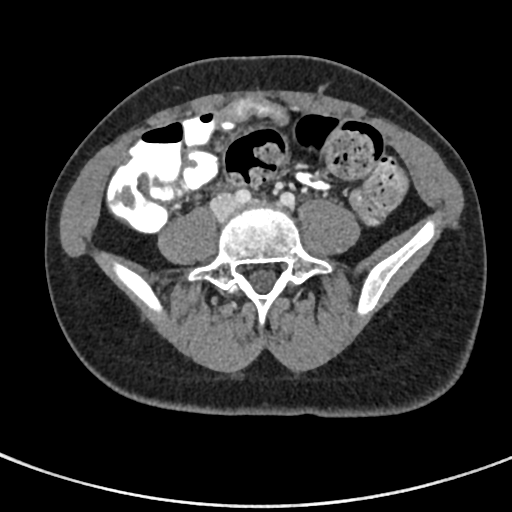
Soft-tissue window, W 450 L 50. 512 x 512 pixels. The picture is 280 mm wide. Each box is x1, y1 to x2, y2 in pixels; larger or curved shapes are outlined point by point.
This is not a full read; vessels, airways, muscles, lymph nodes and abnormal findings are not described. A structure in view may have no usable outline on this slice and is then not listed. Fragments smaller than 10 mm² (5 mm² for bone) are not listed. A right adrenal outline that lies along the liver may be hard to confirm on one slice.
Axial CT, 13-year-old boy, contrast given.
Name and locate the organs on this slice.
Small intestine: outline [245, 95, 269, 98, 284, 105, 291, 111, 289, 123, 284, 126, 271, 122, 255, 123, 229, 134, 219, 151, 217, 175, 171, 205, 165, 205, 142, 190, 144, 180, 168, 184, 181, 176, 184, 118, 222, 107]
Large intestine: outline [174, 120, 181, 121, 184, 132, 179, 176, 165, 183, 150, 178, 144, 178, 140, 183, 144, 195, 165, 207, 167, 221, 154, 233, 140, 233, 109, 213, 105, 202, 106, 188, 118, 161, 134, 139, 152, 126]; outline [264, 124, 277, 127, 284, 135, 290, 150, 290, 163, 287, 170, 277, 179, 256, 191, 248, 191, 228, 183, 221, 171, 221, 153, 226, 140, 241, 130]; outline [301, 113, 366, 120, 383, 133, 388, 143, 385, 154, 401, 164, 409, 178, 410, 188, 401, 203, 378, 225, 369, 227, 364, 224, 348, 200, 348, 193, 364, 180, 362, 178, 340, 180, 329, 171, 321, 156, 296, 146, 292, 126]
Skeleton: outline [116, 264, 119, 264, 137, 274, 149, 286, 159, 303, 160, 309, 158, 311, 151, 308, 120, 279, 114, 268]; outline [259, 208, 283, 213, 297, 230, 303, 250, 331, 268, 330, 271, 316, 272, 298, 284, 288, 280, 270, 304, 262, 323, 256, 305, 237, 283, 231, 291, 205, 278, 188, 278, 196, 268, 209, 265, 218, 256, 222, 231, 233, 218] with a hole [268, 261, 285, 261, 288, 267, 272, 290, 260, 295, 235, 271, 235, 267, 240, 263]; outline [428, 222, 433, 224, 433, 235, 390, 277, 376, 304, 366, 313, 360, 313, 358, 311, 358, 305, 362, 289, 370, 272, 381, 261, 405, 245]
Outer skin contour: outline [266, 54, 325, 58, 370, 76, 414, 108, 451, 145, 471, 177, 481, 209, 487, 252, 487, 285, 479, 330, 471, 354, 457, 379, 438, 397, 416, 409, 378, 417, 204, 415, 161, 409, 133, 401, 94, 377, 80, 362, 58, 324, 44, 268, 44, 222, 56, 179, 78, 145, 119, 102, 173, 68, 218, 56, 259, 57]